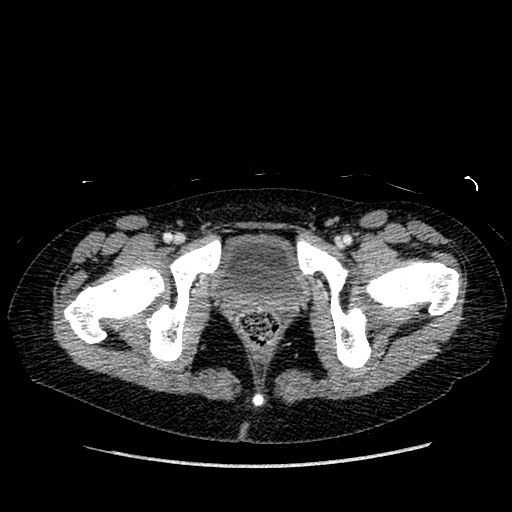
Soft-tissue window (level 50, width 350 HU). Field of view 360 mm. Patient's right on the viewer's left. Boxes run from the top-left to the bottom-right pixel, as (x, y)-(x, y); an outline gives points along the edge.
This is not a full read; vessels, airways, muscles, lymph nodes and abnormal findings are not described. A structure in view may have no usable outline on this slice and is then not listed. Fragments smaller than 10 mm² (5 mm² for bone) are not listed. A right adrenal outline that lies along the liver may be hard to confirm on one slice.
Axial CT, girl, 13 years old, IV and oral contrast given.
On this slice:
Urinary bladder: outline (256, 234) (275, 235) (288, 242) (297, 268) (309, 289) (306, 300) (295, 302) (245, 299) (222, 302) (212, 297) (210, 287) (220, 269) (228, 242) (239, 236)
Rectum: (236, 306)-(281, 355)
Right proximal femur: outline (138, 270) (154, 272) (160, 281) (160, 292) (147, 305) (134, 313) (99, 317) (98, 326) (106, 333) (106, 336) (99, 341) (86, 342) (68, 321) (65, 314) (66, 308) (84, 290) (101, 285) (127, 272)
Left proximal femur: outline (422, 262) (441, 264) (454, 270) (457, 274) (455, 299) (443, 313) (431, 314) (428, 300) (419, 300) (404, 305) (388, 305) (366, 291) (366, 288) (381, 276)
Other bones: outline (214, 240) (217, 240) (220, 245) (217, 267) (211, 273) (198, 272) (188, 290) (189, 299) (182, 330) (181, 353) (174, 360) (161, 360) (150, 350) (151, 330) (146, 322) (164, 304) (173, 309) (177, 303) (176, 281) (170, 266) (186, 253); (253, 395)-(263, 404); outline (300, 241) (326, 252) (346, 271) (344, 282) (337, 293) (337, 299) (345, 315) (353, 308) (358, 308) (365, 317) (364, 333) (370, 354) (360, 367) (347, 366) (337, 356) (335, 327) (330, 312) (332, 297) (330, 283) (321, 270) (317, 269) (310, 274) (302, 271) (299, 266) (297, 251) (297, 245)
Skin surface: outline (232, 188) (297, 188) (360, 202) (409, 200) (440, 210) (462, 223) (490, 254) (505, 291) (503, 318) (487, 362) (439, 399) (390, 423) (335, 439) (277, 447) (219, 443) (173, 435) (97, 409) (33, 379) (14, 338) (9, 307) (25, 270) (54, 237) (77, 222) (99, 214) (135, 210)